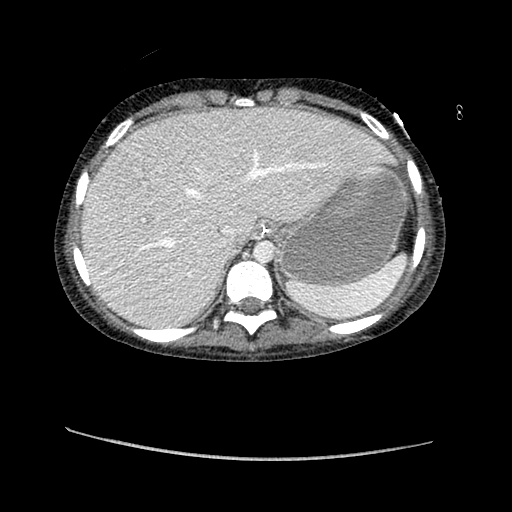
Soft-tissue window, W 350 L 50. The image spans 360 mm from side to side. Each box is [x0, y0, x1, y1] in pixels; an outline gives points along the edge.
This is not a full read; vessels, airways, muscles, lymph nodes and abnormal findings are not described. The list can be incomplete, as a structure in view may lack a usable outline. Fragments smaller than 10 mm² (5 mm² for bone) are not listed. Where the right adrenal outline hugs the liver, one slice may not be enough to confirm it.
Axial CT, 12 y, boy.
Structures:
[{"structure": "vertebral canal", "location": ["[240, 297, 260, 314]"]},
{"structure": "esophagus", "location": ["[252, 219, 277, 239]"], "area": "area 2.2 cm²"},
{"structure": "liver", "location": ["outline 254,107 300,109 343,121 377,139 396,163 369,164 350,171 319,203 295,221 285,223 268,218 257,219 250,233 229,255 213,300 187,323 173,328 151,328 122,317 96,292 83,253 82,208 100,165 125,137 152,122 192,112"], "area": "area 199.0 cm²"},
{"structure": "spleen", "location": ["outline 402,251 406,254 405,267 395,286 376,307 356,317 331,319 319,316 299,305 285,288 289,280 324,287 355,282 377,272"], "area": "area 18.1 cm²"},
{"structure": "stomach", "location": ["outline 380,166 392,170 401,179 407,195 403,225 390,257 369,273 339,284 302,281 283,273 279,259 286,237 342,181 360,170"], "area": "area 50.6 cm²"},
{"structure": "bone", "location": ["outline 76,248 80,251 85,262 85,267 90,282 88,284 82,279 76,267 74,260 74,250", "[76, 173, 88, 203]", "outline 128,120 130,120 131,123 124,133 112,144 107,145 106,143 113,131 122,123", "[135, 328, 192, 342]", "outline 270,310 272,310 276,316 260,324 251,334 240,323 225,319 226,314 230,312 235,314 242,314 245,316 257,316 264,311", "[227, 262, 271, 302]", "[236, 99, 253, 105]", "outline 374,315 378,315 379,318 370,325 355,332 342,334 333,332 330,329 332,326 335,326 340,323 355,321 358,319", "outline 362,114 366,114 377,121 387,132 388,136 384,138 378,135 364,121", "outline 409,161 413,163 420,177 421,190 419,192 416,191 408,173 407,164", "[413, 229, 425, 265]"]},
{"structure": "body surface (skin)", "location": ["outline 184,78 324,78 354,86 391,110 424,157 443,209 443,259 435,283 423,303 397,326 377,337 331,353 279,361 210,361 161,355 112,339 87,322 68,299 56,268 54,232 64,188 91,134 117,104 145,88"]}]